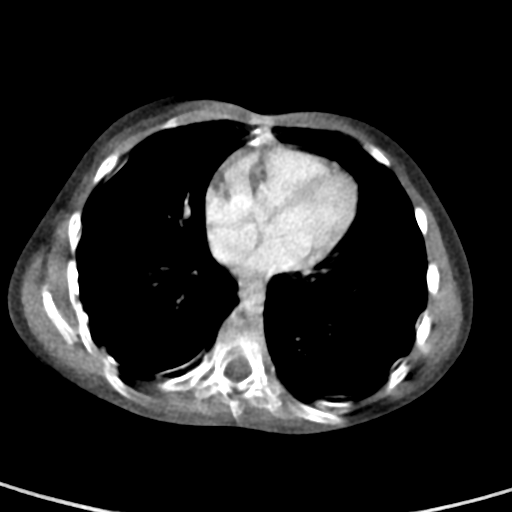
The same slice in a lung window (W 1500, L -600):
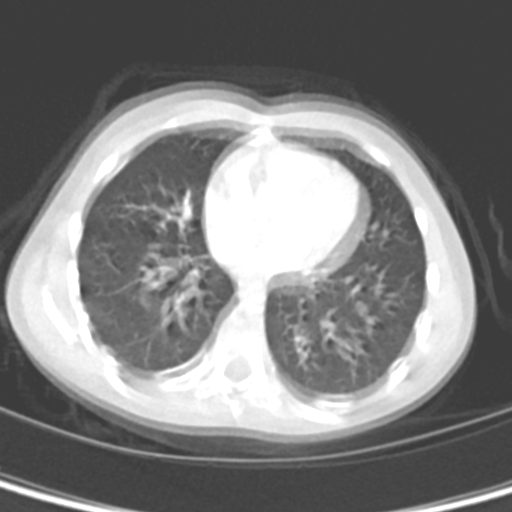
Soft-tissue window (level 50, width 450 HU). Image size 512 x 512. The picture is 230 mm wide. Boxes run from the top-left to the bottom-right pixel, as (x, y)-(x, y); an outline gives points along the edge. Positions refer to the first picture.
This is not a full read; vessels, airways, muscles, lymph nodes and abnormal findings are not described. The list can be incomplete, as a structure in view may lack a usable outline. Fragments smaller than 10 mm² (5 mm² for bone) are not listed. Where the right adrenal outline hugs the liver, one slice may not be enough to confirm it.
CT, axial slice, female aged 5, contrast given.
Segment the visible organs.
| Label | Position |
|---|---|
| Right lung | outline (212, 124) (244, 132) (239, 139) (240, 145) (213, 171) (203, 197) (207, 248) (210, 256) (234, 281) (237, 300) (220, 321) (209, 345) (179, 365) (157, 371) (148, 378) (137, 377) (123, 371) (108, 348) (94, 340) (90, 317) (80, 298) (76, 252) (82, 237) (84, 209) (92, 193) (113, 177) (136, 147) (148, 138) (184, 126) with a hole (188, 192) (192, 215) (181, 227) (178, 219) |
| Heart | outline (252, 146) (280, 147) (312, 154) (342, 170) (355, 183) (356, 203) (347, 227) (327, 254) (311, 267) (287, 272) (247, 271) (222, 263) (210, 251) (206, 213) (208, 189) (221, 165) (233, 152) |
| Esophagus | (241, 292)-(264, 303) |
| Left lung | outline (285, 134) (343, 138) (356, 144) (374, 163) (395, 177) (411, 205) (423, 239) (425, 304) (415, 318) (413, 336) (407, 351) (365, 393) (321, 393) (309, 397) (284, 380) (268, 348) (264, 310) (269, 290) (297, 284) (312, 288) (316, 281) (325, 278) (345, 260) (364, 232) (358, 217) (360, 185) (356, 178) (337, 160) (302, 143) (282, 140) |
| Bones | outline (44, 290) (50, 294) (57, 311) (73, 331) (73, 339) (70, 343) (65, 339) (44, 308) (42, 295); outline (70, 262) (74, 263) (77, 272) (76, 280) (78, 289) (74, 296) (74, 300) (79, 304) (81, 310) (87, 317) (86, 326) (90, 338) (90, 350) (84, 344) (82, 337) (78, 331) (78, 317) (70, 299) (67, 279) (67, 270); (68, 214)-(79, 248); (95, 156)-(116, 180); (104, 357)-(123, 392); outline (244, 334) (255, 336) (260, 347) (261, 362) (267, 385) (279, 402) (273, 410) (266, 406) (269, 399) (265, 393) (261, 396) (246, 397) (244, 394) (247, 389) (238, 387) (238, 384) (251, 374) (252, 368) (248, 359) (236, 345) (232, 346) (224, 356) (227, 362) (223, 369) (223, 375) (231, 383) (225, 394) (217, 391) (204, 395) (199, 391) (200, 385) (213, 373) (214, 368) (212, 366) (190, 389) (165, 389) (163, 387) (169, 380) (194, 370) (205, 360) (209, 361) (218, 343) (231, 342) (238, 335); (167, 120)-(174, 125); (230, 401)-(237, 413); (251, 129)-(270, 145); (302, 406)-(337, 421); (320, 402)-(345, 407); (372, 149)-(387, 163); (389, 365)-(405, 388); (416, 208)-(427, 232); (417, 315)-(429, 346); (427, 264)-(439, 293) |
| Skin surface | outline (192, 94) (221, 95) (256, 108) (305, 105) (351, 116) (388, 135) (418, 165) (457, 233) (469, 267) (473, 292) (471, 327) (465, 345) (447, 372) (425, 393) (365, 423) (318, 435) (286, 436) (237, 428) (175, 425) (134, 415) (80, 393) (50, 372) (25, 346) (9, 314) (8, 284) (23, 247) (74, 167) (95, 139) (126, 112) (149, 102) |